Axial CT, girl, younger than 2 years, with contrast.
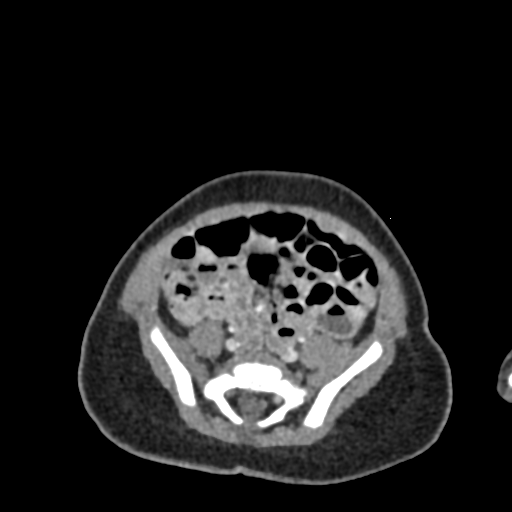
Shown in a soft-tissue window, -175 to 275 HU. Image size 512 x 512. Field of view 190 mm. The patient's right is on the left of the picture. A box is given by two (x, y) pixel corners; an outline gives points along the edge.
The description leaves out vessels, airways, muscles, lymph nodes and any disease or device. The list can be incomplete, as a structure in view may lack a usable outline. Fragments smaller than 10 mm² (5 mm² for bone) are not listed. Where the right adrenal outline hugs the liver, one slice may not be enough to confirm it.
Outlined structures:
Small intestine: outline (266, 210) (303, 213) (359, 245) (372, 257) (380, 277) (376, 304) (352, 338) (343, 340) (314, 332) (280, 355) (263, 350) (237, 353) (237, 338) (226, 320) (228, 294) (218, 262) (234, 263) (242, 268) (263, 297) (263, 319) (267, 329) (278, 329) (285, 323) (271, 291) (281, 258) (273, 251) (256, 247) (249, 217)
Large intestine: outline (240, 214) (251, 225) (255, 249) (271, 252) (279, 258) (279, 267) (269, 292) (282, 316) (282, 325) (276, 328) (266, 325) (265, 298) (241, 264) (212, 259) (209, 260) (219, 267) (225, 287) (224, 314) (206, 318) (189, 327) (180, 325) (170, 311) (160, 283) (170, 246) (178, 237) (193, 234) (199, 226)
Bones: outline (156, 327) (158, 328) (167, 344) (178, 360) (187, 370) (190, 376) (191, 387) (195, 401) (193, 405) (185, 404) (180, 399) (171, 369) (161, 352) (151, 340) (151, 332); outline (255, 362) (278, 368) (282, 379) (305, 391) (301, 403) (290, 408) (279, 421) (266, 426) (260, 426) (258, 422) (269, 417) (285, 403) (285, 400) (275, 392) (237, 386) (226, 390) (223, 397) (233, 412) (242, 420) (241, 423) (232, 421) (212, 399) (204, 394) (204, 388) (210, 380) (225, 373) (232, 376) (237, 365); outline (375, 341) (379, 343) (382, 350) (378, 358) (355, 374) (337, 391) (331, 400) (320, 425) (314, 428) (305, 425) (304, 421) (322, 388) (342, 374) (360, 358)
Skin surface: outline (240, 170) (297, 170) (332, 178) (364, 198) (395, 235) (419, 279) (431, 328) (451, 374) (451, 405) (447, 420) (439, 436) (421, 453) (382, 471) (341, 483) (289, 485) (241, 474) (206, 473) (139, 457) (113, 443) (90, 417) (78, 385) (80, 348) (92, 311) (114, 267) (140, 232) (181, 196) (203, 182)